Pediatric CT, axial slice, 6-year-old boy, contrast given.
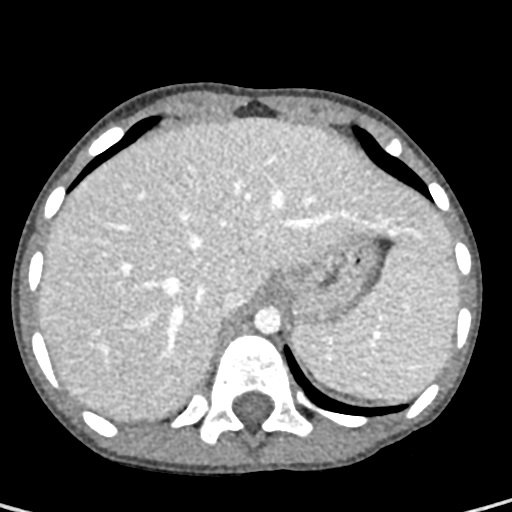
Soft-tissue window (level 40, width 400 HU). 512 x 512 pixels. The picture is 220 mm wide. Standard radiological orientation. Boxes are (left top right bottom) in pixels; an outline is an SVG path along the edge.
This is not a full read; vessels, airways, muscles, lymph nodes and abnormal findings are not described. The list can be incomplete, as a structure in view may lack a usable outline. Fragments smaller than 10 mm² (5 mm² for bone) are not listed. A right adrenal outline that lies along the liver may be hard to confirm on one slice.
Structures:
Liver: outline M254 118L311 126L334 136L357 152L378 174L421 199L439 215L449 234L457 270L458 311L455 324L444 280L424 250L384 235L352 234L302 267L277 270L248 296L237 290L224 295L213 356L199 384L181 407L160 417L133 422L115 420L98 413L63 383L40 328L39 298L46 247L58 215L74 191L93 172L145 140L179 128Z; about 127.0 cm² on this slice
Right lung: outline M146 119H156V121L152 123L143 132L140 133L130 143L112 153L106 159L98 163L91 170L85 173L84 172L86 167L96 157L105 152L109 148H111L115 144H117L134 125Z; about 1.3 cm² on this slice
Spinal canal: (231 391 273 423)
Esophagus: (271 274 300 291)
Left lung: outline M288 353L293 357L303 377L318 392L331 400H334L346 406H353L355 408L395 409H391L384 413H376L373 415H358L355 413H341L339 411H333L331 409L321 407L309 397L306 390L296 380L290 368V364L288 362Z; outline M355 129L365 131L385 153L403 163L425 185L427 194H424L413 185L401 180L383 167H381L366 152L360 138L356 134Z; about 4.1 cm² on this slice
Spleen: outline M395 245L410 246L424 253L443 283L452 316V336L445 360L425 386L405 397L370 399L336 390L317 379L304 365L292 343V330L297 326L327 323L343 317L375 285L386 255Z; about 28.6 cm² on this slice
Stomach: outline M353 236L369 238L379 250V264L372 281L353 302L336 314L316 321H297L292 313L291 300L300 286L303 272L339 242Z; about 9.1 cm² on this slice
Skeleton: (29 252 42 290); outline M37 332L42 337L50 361L53 375L57 382L56 387L46 377L33 351L32 338Z; (45 187 64 217); (83 411 116 436); (89 127 123 155); outline M195 395H200L205 399L207 403V409L193 423L174 427L172 425L173 422L188 407L192 398Z; outline M244 335L263 338L279 354L293 406L311 425V430L305 435L277 429L265 430L262 425L274 410L275 404L268 394L255 388L236 395L232 400L231 410L242 427L221 431L214 443L201 437V429L212 406L211 394L220 360L230 343Z; (297 392 312 407); (316 409 366 426); (386 139 401 155); (407 385 438 417); (429 183 448 210); (455 243 470 274); (457 308 470 347)
Outer skin contour: outline M192 82L326 90L375 108L399 126L424 153L453 192L469 223L479 255L482 301L479 328L465 373L435 418L354 465L315 473L266 471L223 477L163 473L121 465L92 451L58 421L39 396L24 367L12 322L11 282L18 243L40 191L79 140L114 108L144 92Z